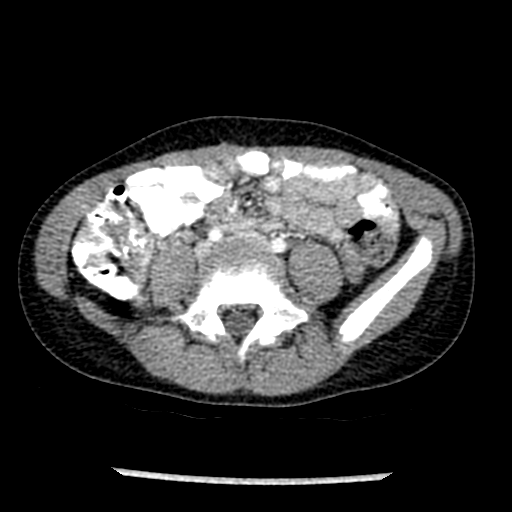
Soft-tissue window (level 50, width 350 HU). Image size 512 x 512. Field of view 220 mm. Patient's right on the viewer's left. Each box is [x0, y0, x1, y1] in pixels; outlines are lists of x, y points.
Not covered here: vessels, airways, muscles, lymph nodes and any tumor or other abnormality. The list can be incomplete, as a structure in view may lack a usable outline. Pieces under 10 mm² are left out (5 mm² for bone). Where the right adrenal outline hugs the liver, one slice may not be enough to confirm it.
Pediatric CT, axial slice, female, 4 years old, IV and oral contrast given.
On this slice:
- Large intestine: outline 118,182 126,186 125,203 140,217 150,245 145,285 139,293 127,298 108,296 89,285 76,267 71,253 79,225; outline 358,219 375,219 385,224 394,234 397,246 393,255 387,261 378,265 368,265 359,281 349,282 344,275 339,248 347,227
- Small intestine: outline 250,151 349,164 360,172 377,175 395,198 398,226 395,228 377,215 361,215 346,224 339,243 335,245 321,235 295,231 279,217 269,215 263,198 248,188 236,195 215,222 193,242 171,243 153,236 144,217 129,199 130,187 126,177 133,172 157,166 196,164
- Bones: outline 264,267 263,272 270,283 277,286 282,296 295,308 303,310 307,315 305,321 300,321 291,329 285,329 275,335 272,342 261,344 257,337 244,348 247,337 264,313 257,303 220,304 216,314 224,332 215,333 213,339 199,330 193,330 180,317 188,312 201,290 210,287 209,283 217,272 234,278 253,270 260,274; outline 422,238 425,238 431,246 429,263 413,275 392,296 358,336 352,340 345,341 343,339 344,335 340,332 341,326 362,303 402,268
- Skin surface: outline 215,115 287,118 331,126 429,170 457,192 467,209 473,231 474,287 465,324 440,358 422,371 386,386 297,407 259,408 201,404 108,384 73,370 43,346 25,317 18,291 20,247 36,211 65,181 102,158 166,126